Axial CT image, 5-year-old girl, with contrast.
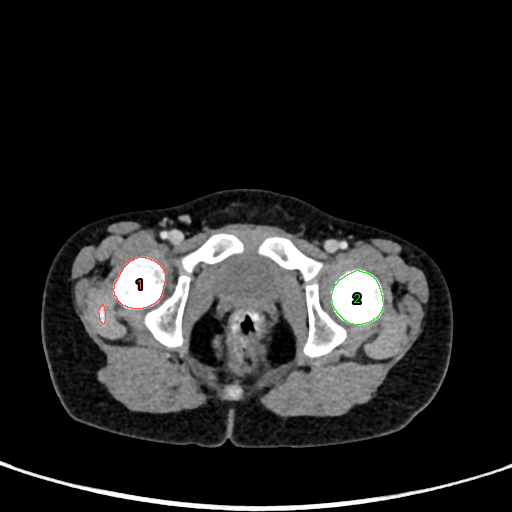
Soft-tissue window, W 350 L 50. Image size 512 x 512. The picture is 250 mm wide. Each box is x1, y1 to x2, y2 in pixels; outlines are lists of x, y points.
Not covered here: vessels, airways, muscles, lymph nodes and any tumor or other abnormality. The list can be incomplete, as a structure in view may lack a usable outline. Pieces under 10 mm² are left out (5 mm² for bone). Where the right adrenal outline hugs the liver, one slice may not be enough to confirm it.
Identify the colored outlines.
1: upper right femur
2: head of the left femur
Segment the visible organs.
- Upper right femur: x1=98 y1=304 x2=105 y2=323; x1=113 y1=257 x2=165 y2=308; area 5.3 cm²
- Bladder: x1=216 y1=255 x2=274 y2=299; area 5.1 cm²
- Rectum: outline [238, 306, 250, 306, 261, 310, 266, 314, 269, 324, 269, 339, 265, 360, 261, 368, 249, 376, 233, 373, 228, 366, 226, 357, 226, 325, 230, 314]; area 6.3 cm²
- Head of the left femur: x1=331 y1=270 x2=383 y2=324; area 5.3 cm²
- Remaining bones: outline [182, 276, 186, 276, 188, 278, 188, 284, 187, 295, 183, 303, 183, 311, 181, 315, 181, 343, 176, 346, 168, 346, 154, 336, 146, 324, 146, 316, 174, 294, 178, 282]; outline [217, 234, 228, 234, 234, 236, 241, 243, 242, 249, 214, 263, 199, 261, 189, 271, 186, 270, 183, 265, 184, 259, 198, 250, 210, 238]; outline [269, 238, 284, 238, 288, 240, 302, 254, 318, 263, 320, 267, 315, 275, 310, 279, 306, 279, 299, 269, 289, 269, 283, 267, 271, 257, 263, 254, 260, 251, 260, 247]; outline [310, 285, 315, 285, 317, 287, 320, 308, 345, 332, 345, 337, 340, 343, 328, 352, 316, 356, 310, 356, 304, 351, 310, 332, 309, 308, 306, 299, 306, 289]
- Body surface (skin): outline [241, 188, 292, 196, 340, 218, 387, 231, 423, 250, 438, 266, 451, 298, 451, 354, 436, 394, 405, 426, 382, 437, 323, 447, 246, 448, 236, 446, 228, 439, 220, 447, 197, 448, 134, 439, 103, 429, 94, 431, 78, 423, 65, 410, 50, 378, 41, 334, 46, 277, 61, 246, 80, 228, 107, 216, 173, 206, 213, 192]